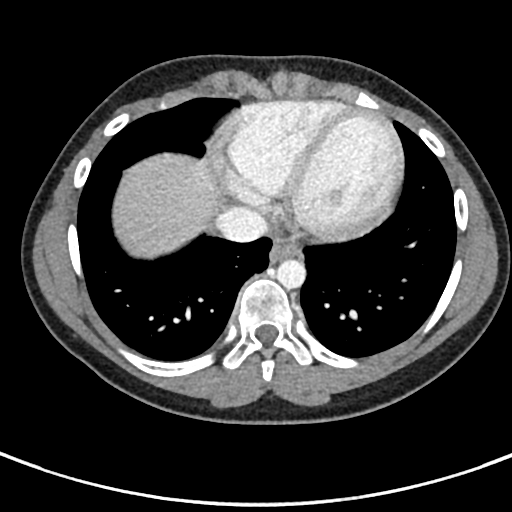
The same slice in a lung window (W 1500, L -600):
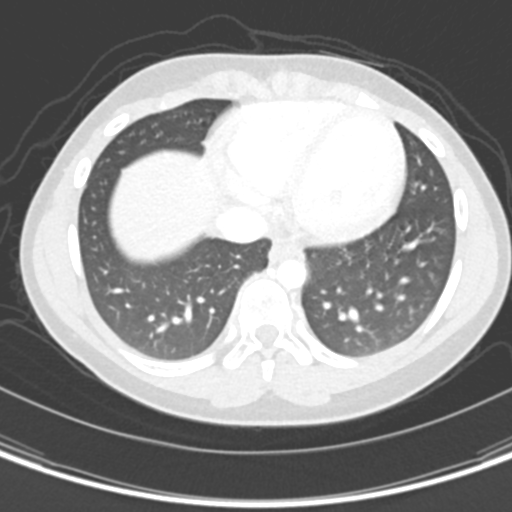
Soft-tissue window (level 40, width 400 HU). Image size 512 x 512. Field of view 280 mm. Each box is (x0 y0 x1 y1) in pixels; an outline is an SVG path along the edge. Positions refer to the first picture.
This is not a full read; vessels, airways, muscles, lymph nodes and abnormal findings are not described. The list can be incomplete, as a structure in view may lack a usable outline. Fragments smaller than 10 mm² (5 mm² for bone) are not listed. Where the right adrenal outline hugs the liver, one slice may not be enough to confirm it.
CT, axial slice, boy aged 13, contrast given.
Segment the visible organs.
Vertebral canal: outline M265 324L274 326L278 331L276 338L269 343H264L260 341L255 335L256 329L259 326Z
Right lung: outline M198 98L230 100L232 105L209 128L201 142L200 154L162 149L136 159L121 170L109 203L111 235L127 258L144 264L181 254L201 238H220L237 244L266 238L271 245L266 267L254 271L239 286L231 312L213 342L199 353L182 359H161L147 355L121 339L94 306L80 256L78 205L96 159L119 132L149 114Z with a hole M188 302L192 306L190 322L183 319Z
Left lung: outline M396 123L412 132L432 152L449 182L455 219L451 268L435 305L408 337L367 355H343L328 348L314 334L306 319L300 300L308 277L304 251L312 246L339 245L362 238L394 213L406 179V156Z with a hole M351 307L358 312V320H340L339 314L346 313Z
Heart: outline M290 99L356 104L382 114L392 123L403 152L404 177L395 206L377 226L350 239L308 243L251 206L230 197L216 183L208 168L205 150L223 121L247 104Z
Esophagus: outline M281 239H289L296 242L301 249V256L299 258L288 257L272 264L269 259L270 251L274 244Z
Liver: outline M160 153H182L198 158L221 196L224 207L199 234L181 247L156 258H137L130 255L116 237L112 226V204L123 173L134 164Z
Bone: outline M71 225L75 228L76 231L79 254V273H77L74 269L68 247V229Z; outline M84 158H87L90 161V167L85 181L82 185L77 187L74 184V174L77 165Z; (104 114 128 135); outline M121 351L130 353L145 360L163 363L186 362L210 355L211 363L187 374L177 376H160L148 373L140 369L133 364Z; outline M257 280H270L285 294L292 314L290 333L309 353L311 361L308 364L299 363L291 352L274 345L279 330L271 323H262L253 334L261 347L248 354L237 367L229 368L224 365V359L242 337L238 317L243 293Z; (226 326 236 340); (262 360 273 380); outline M298 321H301L305 331L326 349L334 354L350 359L354 361L356 364L351 367L345 368L336 367L316 358L312 353L310 344L296 329Z; (356 93 377 108); outline M421 129L429 131L439 140L444 149V154L442 156L437 155L421 138L419 135V131Z; outline M458 261L461 262V271L454 292L441 315L434 324L425 331L426 326L433 315L450 278L452 270Z; outline M459 189L464 193L467 202L468 213L464 229L460 228L457 224L455 215L454 195L456 191Z
Body surface (skin): outline M200 54H249L256 57L309 54L355 62L390 78L422 100L469 149L510 225V288L481 336L436 379L400 401L347 419L303 425L216 423L163 411L119 391L65 349L46 328L26 289L20 259L24 224L42 181L76 129L123 82L161 62Z